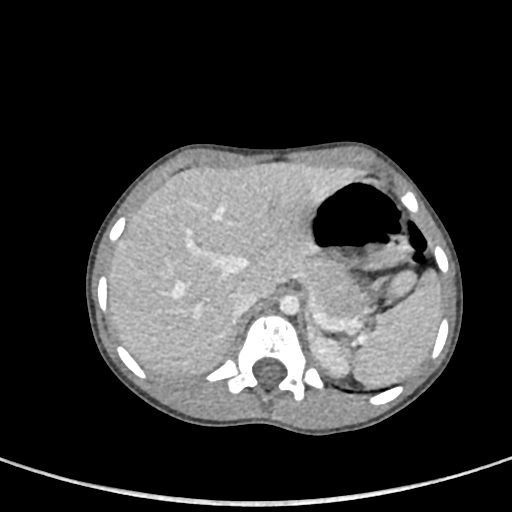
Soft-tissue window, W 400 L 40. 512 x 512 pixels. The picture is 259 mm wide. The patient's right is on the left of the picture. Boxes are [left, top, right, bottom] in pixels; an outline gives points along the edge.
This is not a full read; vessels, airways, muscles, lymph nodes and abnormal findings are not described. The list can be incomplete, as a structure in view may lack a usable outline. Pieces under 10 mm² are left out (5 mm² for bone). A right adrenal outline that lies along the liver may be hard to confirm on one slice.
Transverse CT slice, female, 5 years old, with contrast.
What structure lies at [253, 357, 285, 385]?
Spinal canal.
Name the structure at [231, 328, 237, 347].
Right adrenal gland.
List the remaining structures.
Liver: outline 278,162 344,167 368,173 333,187 311,206 305,227 315,253 304,258 302,269 294,278 279,284 269,297 257,300 239,318 227,351 218,364 188,379 164,379 150,374 122,343 108,303 109,269 128,222 157,188 183,170 193,167 249,167
Spleen: outline 427,268 432,268 439,276 441,305 437,332 425,362 415,374 402,382 366,387 356,379 353,362 376,326 378,317 398,303 387,297 389,283 404,269 421,276
Stomach: outline 356,179 368,180 388,190 403,211 407,255 395,267 357,270 320,252 310,239 309,218 316,204 332,190
Pancreas: outline 313,256 327,258 344,266 351,287 368,308 367,314 361,320 340,324 330,323 324,318 317,302 312,279 304,266 305,260
Large intestine: [407, 217, 429, 265]
Left adrenal gland: [304, 309, 323, 342]
Left kidney: [310, 337, 350, 378]
Skeleton: [98, 279, 106, 307]; [110, 219, 123, 239]; [118, 348, 143, 376]; outline 269,316 282,318 293,328 303,355 304,370 315,370 321,381 318,387 304,381 303,395 299,399 290,390 280,387 288,371 279,359 272,356 266,355 254,362 251,370 255,384 237,392 229,388 227,378 214,381 209,379 209,376 226,362 238,361 252,325 258,319; [372, 387, 400, 403]; [402, 193, 417, 210]; [433, 322, 447, 355]; [435, 248, 447, 270]
Outer skin contour: outline 327,142 358,142 388,156 410,177 443,224 459,264 462,313 455,347 442,372 417,398 389,417 367,427 331,435 298,433 263,424 199,425 173,417 147,403 130,390 105,362 94,339 88,314 88,258 95,236 110,209 150,165 183,146 220,144 283,148